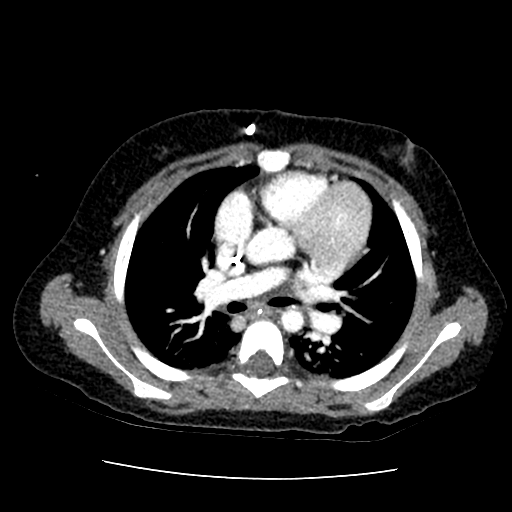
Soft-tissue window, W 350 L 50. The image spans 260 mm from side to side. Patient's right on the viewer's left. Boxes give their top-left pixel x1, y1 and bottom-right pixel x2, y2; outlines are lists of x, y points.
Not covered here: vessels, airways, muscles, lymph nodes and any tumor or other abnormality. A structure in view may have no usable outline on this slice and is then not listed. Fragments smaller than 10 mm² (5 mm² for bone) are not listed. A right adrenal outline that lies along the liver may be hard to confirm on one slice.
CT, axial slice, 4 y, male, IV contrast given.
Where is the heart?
Outline [285, 170, 330, 173, 357, 184, 371, 204, 369, 231, 355, 262, 321, 293, 301, 297, 276, 290, 257, 297, 243, 297, 228, 287, 216, 269, 216, 214, 225, 197, 236, 188, 257, 176].
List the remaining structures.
Vertebral canal: x1=249 y1=355 x2=271 y2=376
Right lung: outline [244, 167, 253, 168, 255, 173, 234, 185, 220, 199, 213, 214, 209, 241, 203, 252, 196, 255, 202, 272, 196, 282, 190, 284, 196, 312, 169, 321, 167, 326, 174, 326, 169, 339, 163, 347, 153, 349, 134, 327, 126, 305, 126, 279, 136, 239, 149, 218, 187, 180, 211, 170] with a hole [200, 198, 201, 209, 192, 220, 190, 242, 186, 244, 185, 231, 180, 226, 185, 225]; outline [194, 324, 197, 325, 197, 330, 192, 335, 188, 335, 181, 341, 179, 347, 171, 354, 172, 357, 170, 359, 166, 354, 174, 339, 174, 336, 178, 334, 186, 326, 191, 326]; outline [216, 314, 223, 315, 225, 320, 223, 329, 219, 327, 217, 329, 217, 332, 226, 337, 229, 337, 231, 334, 235, 335, 237, 339, 235, 341, 232, 341, 229, 346, 224, 345, 224, 349, 221, 351, 218, 347, 218, 342, 215, 339, 213, 339, 212, 342, 215, 345, 215, 349, 213, 349, 212, 351, 214, 355, 206, 361, 197, 361, 198, 355, 195, 352, 190, 354, 190, 358, 183, 355, 178, 359, 177, 356, 186, 344, 195, 342, 207, 334, 206, 323, 210, 319, 213, 321]
Left lung: outline [376, 198, 380, 198, 394, 216, 403, 235, 413, 272, 411, 310, 397, 338, 378, 359, 355, 373, 339, 375, 337, 371, 333, 372, 332, 363, 342, 362, 333, 351, 341, 352, 343, 348, 335, 338, 351, 315, 373, 326, 375, 322, 372, 319, 356, 310, 361, 297, 357, 292, 383, 273, 390, 258, 387, 254, 377, 269, 360, 283, 350, 287, 336, 286, 372, 250, 369, 240]
Esophagus: x1=244 y1=304 x2=274 y2=320
Bone: outline [79, 318, 89, 320, 93, 324, 106, 349, 125, 370, 140, 381, 160, 389, 168, 393, 170, 396, 166, 399, 137, 395, 134, 392, 134, 385, 130, 377, 111, 360, 102, 347, 92, 336, 75, 327, 74, 322]; outline [137, 216, 137, 226, 125, 271, 122, 294, 121, 298, 119, 299, 114, 291, 114, 269, 116, 258, 122, 238, 130, 224]; outline [134, 349, 138, 349, 145, 352, 158, 361, 183, 372, 188, 377, 184, 380, 167, 380, 161, 378, 141, 362]; outline [236, 373, 242, 374, 248, 378, 253, 377, 257, 379, 268, 380, 278, 377, 284, 377, 287, 379, 287, 381, 284, 384, 279, 385, 257, 397, 246, 387, 234, 379, 233, 375]; x1=239 y1=321 x2=283 y2=364; x1=258 y1=151 x2=288 y2=170; outline [404, 346, 405, 347, 402, 354, 393, 367, 384, 376, 374, 383, 355, 391, 344, 391, 334, 387, 334, 384, 336, 382, 351, 378, 369, 370, 393, 355]; outline [453, 322, 456, 322, 460, 326, 460, 329, 457, 334, 453, 337, 442, 341, 431, 351, 422, 364, 396, 389, 393, 393, 390, 402, 386, 406, 379, 409, 369, 409, 366, 407, 365, 405, 367, 403, 380, 398, 396, 384, 399, 383, 419, 363, 436, 340, 440, 332, 449, 323]; outline [394, 202, 398, 203, 404, 211, 412, 223, 419, 239, 421, 253, 421, 275, 419, 277, 416, 274, 410, 250, 396, 213]
Body surface (skin): outline [213, 108, 273, 109, 378, 124, 401, 132, 434, 158, 457, 195, 473, 239, 501, 289, 505, 304, 492, 351, 480, 376, 468, 391, 397, 423, 363, 425, 340, 433, 235, 431, 157, 424, 124, 415, 96, 403, 31, 364, 20, 349, 14, 332, 14, 308, 18, 295, 32, 271, 66, 230, 96, 173, 109, 156, 138, 131, 178, 114]